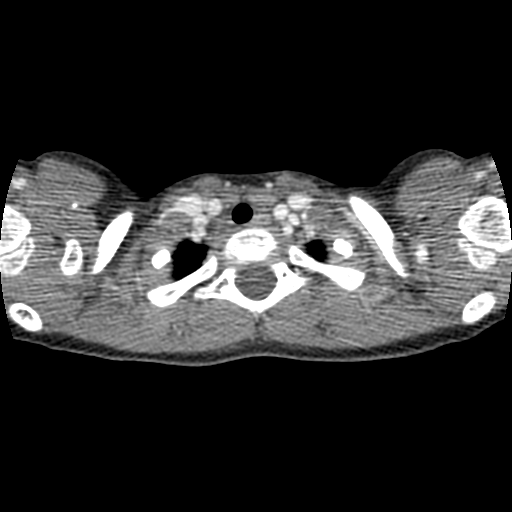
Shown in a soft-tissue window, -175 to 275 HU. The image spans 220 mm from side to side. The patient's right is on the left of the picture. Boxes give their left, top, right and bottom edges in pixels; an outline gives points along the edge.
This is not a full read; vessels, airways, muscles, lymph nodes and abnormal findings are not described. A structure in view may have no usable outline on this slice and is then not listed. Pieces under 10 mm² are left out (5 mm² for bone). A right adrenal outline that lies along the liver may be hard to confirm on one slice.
Axial CT image, 5 y, male, with intravenous and oral contrast.
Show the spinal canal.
Outline (251, 265) (262, 266) (268, 269) (277, 279) (277, 283) (274, 289) (262, 297) (248, 297) (240, 292) (236, 286) (236, 280) (238, 276) (244, 269).
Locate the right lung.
Outline (188, 242) (203, 247) (203, 256) (198, 265) (194, 269) (184, 274) (178, 274) (176, 270) (175, 255) (180, 246).
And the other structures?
Esophagus: left=252, top=214, right=271, bottom=225
Left lung: left=312, top=244, right=320, bottom=254
Bones: outline (7, 206) (14, 209) (29, 222) (30, 229) (25, 237) (31, 238) (34, 246) (31, 249) (33, 250) (28, 256) (25, 265) (16, 274) (4, 273) (1, 271) (0, 265) (0, 239) (5, 208); outline (15, 303) (23, 303) (35, 311) (41, 321) (41, 327) (36, 330) (31, 330) (27, 329) (18, 323) (10, 315) (9, 312) (10, 307); outline (71, 239) (76, 240) (81, 248) (82, 261) (79, 269) (75, 273) (71, 275) (66, 275) (62, 271) (60, 263) (64, 256) (66, 242); outline (125, 212) (131, 213) (131, 222) (125, 235) (109, 261) (101, 270) (93, 273) (93, 266) (98, 256) (98, 247) (101, 235) (114, 219); outline (212, 256) (216, 258) (217, 263) (216, 269) (213, 274) (190, 287) (173, 303) (167, 306) (160, 307) (153, 304) (148, 298) (147, 294) (151, 290) (162, 285) (181, 280) (199, 269); left=151, top=247, right=170, bottom=268; outline (279, 262) (284, 262) (292, 272) (305, 278) (305, 282) (296, 290) (260, 312) (251, 311) (226, 299) (214, 297) (202, 298) (194, 295) (199, 289) (207, 287) (217, 279) (226, 268) (232, 267) (235, 269) (234, 285) (245, 297) (255, 301) (265, 299) (272, 292) (278, 280) (271, 266); outline (252, 228) (266, 230) (271, 234) (276, 242) (276, 247) (272, 249) (270, 251) (271, 252) (262, 260) (249, 260) (247, 262) (237, 263) (235, 256) (230, 259) (228, 258) (223, 253) (226, 248) (225, 247) (227, 241) (234, 234); outline (291, 246) (296, 246) (303, 253) (318, 263) (350, 267) (363, 272) (364, 277) (361, 283) (355, 289) (345, 289) (325, 274) (317, 270) (313, 270) (302, 265) (293, 263) (290, 260) (290, 255) (288, 252); left=333, top=238, right=352, bottom=257; outline (353, 196) (363, 200) (371, 206) (388, 225) (393, 234) (393, 252) (397, 260) (402, 265) (404, 273) (407, 275) (400, 275) (389, 264) (381, 250) (377, 247) (377, 244) (372, 235) (352, 208) (349, 200); left=416, top=245, right=427, bottom=261; outline (490, 196) (502, 200) (505, 204) (509, 221) (508, 238) (510, 240) (510, 249) (504, 252) (499, 251) (494, 256) (494, 262) (485, 269) (481, 269) (472, 264) (467, 257) (468, 253) (458, 244) (459, 239) (466, 237) (460, 231) (458, 222) (470, 206) (481, 198); outline (485, 292) (491, 293) (495, 300) (492, 307) (479, 318) (471, 322) (464, 321) (462, 316) (466, 304) (476, 296)
Skin surface: outline (425, 150) (444, 150) (485, 158) (494, 167) (510, 205) (510, 304) (492, 325) (470, 338) (423, 353) (368, 361) (254, 357) (214, 365) (180, 366) (105, 359) (29, 342) (14, 331) (1, 305) (4, 301) (0, 282) (1, 205) (19, 167) (42, 154) (58, 151) (80, 154) (111, 170) (136, 192) (149, 193) (205, 173) (297, 171) (342, 184) (364, 185) (377, 180) (405, 158)